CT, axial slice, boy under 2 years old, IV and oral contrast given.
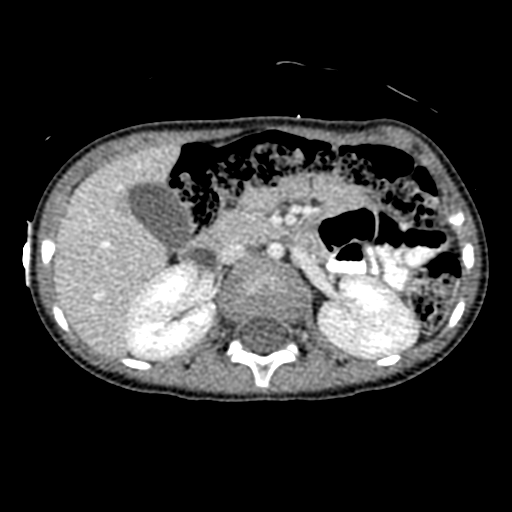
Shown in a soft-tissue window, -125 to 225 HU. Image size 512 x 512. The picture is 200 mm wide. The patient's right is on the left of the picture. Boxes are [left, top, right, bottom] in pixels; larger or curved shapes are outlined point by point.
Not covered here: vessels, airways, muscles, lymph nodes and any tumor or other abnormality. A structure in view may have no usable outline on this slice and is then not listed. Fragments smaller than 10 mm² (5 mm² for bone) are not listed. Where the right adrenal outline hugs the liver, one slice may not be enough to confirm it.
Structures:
- Vertebral canal: [239, 312, 291, 354]
- Liver: outline 169,144 179,144 180,147 166,179 162,182 136,179 123,190 127,211 158,242 165,262 136,290 127,305 123,321 126,355 119,359 106,357 79,337 58,302 53,279 58,229 72,194 89,174 116,158; area 23.0 cm²
- Gallbladder: outline 138,180 147,180 164,185 176,194 188,219 189,241 182,249 166,251 163,245 135,219 128,209 124,198 125,190 131,183; area 4.7 cm²
- Pancreas: [215, 211, 277, 244]; area 2.4 cm²
- Duodenum: outline 212,229 220,240 225,244 225,247 221,254 219,268 215,271 201,272 195,265 188,261 180,259 178,256 184,249 197,241; area 1.8 cm²
- Small bowel: outline 306,174 323,174 349,186 364,187 373,200 401,225 411,229 447,231 451,236 450,243 423,262 400,292 379,277 367,273 347,272 331,278 292,242 291,228 304,209 300,203 289,203 267,213 248,211 240,204 249,188 277,190 286,179; area 18.1 cm²
- Large bowel: outline 267,127 340,144 380,142 408,150 430,169 437,182 444,225 436,228 407,225 389,214 365,186 344,183 328,173 307,172 289,175 277,187 256,185 246,188 232,209 223,212 201,236 191,241 188,212 177,193 165,183 181,145 189,141 223,142; [166, 251, 178, 265]; outline 448,248 452,249 459,257 462,265 462,276 442,325 437,331 427,333 423,331 416,314 402,295 412,276 434,255; area 29.2 cm²
- Right kidney: outline 181,262 194,266 198,276 190,293 175,307 172,318 211,301 215,306 213,323 201,339 174,357 157,361 137,357 128,350 125,342 130,304 145,285; area 8.9 cm²
- Left kidney: outline 350,274 379,280 410,310 418,324 418,335 409,347 383,357 359,358 339,349 324,336 318,327 318,310 322,304 330,301 349,314 357,312 357,306 340,289 340,280; area 9.0 cm²
- Bone: [41, 240, 54, 263]; [54, 307, 67, 329]; [123, 359, 149, 369]; outline 235,341 240,344 241,348 244,351 262,357 268,356 280,350 285,350 291,344 295,346 296,352 292,361 284,362 274,369 269,377 266,386 260,386 256,384 254,373 248,365 238,361 232,361 232,355 229,354 228,351 230,345; [377, 354, 399, 365]; [449, 302, 464, 326]; [451, 215, 462, 223]; [463, 244, 473, 267]
- Body surface (skin): outline 230,118 388,119 417,129 441,150 463,181 479,214 487,245 488,275 483,302 475,320 444,358 403,383 345,397 309,401 224,402 185,399 120,387 89,373 59,347 38,315 23,266 30,221 55,173 85,145 122,128 157,121